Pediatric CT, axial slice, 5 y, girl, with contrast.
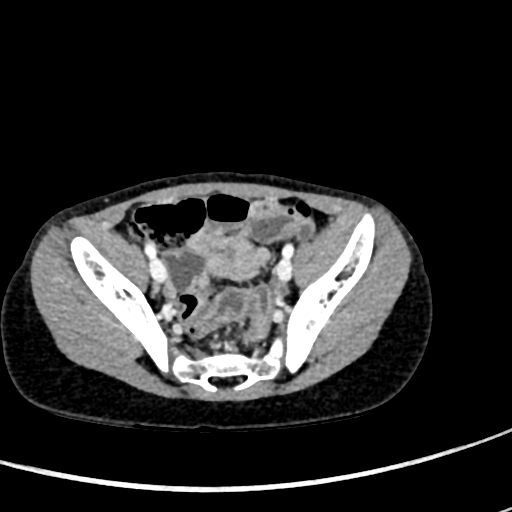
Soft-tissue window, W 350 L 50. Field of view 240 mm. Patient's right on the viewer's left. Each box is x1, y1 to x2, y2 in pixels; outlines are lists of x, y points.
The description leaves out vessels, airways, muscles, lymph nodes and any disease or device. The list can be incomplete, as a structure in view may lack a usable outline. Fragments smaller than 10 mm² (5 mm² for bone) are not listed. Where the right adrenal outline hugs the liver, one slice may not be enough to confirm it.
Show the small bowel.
Outline [213, 193, 273, 200, 283, 206, 281, 213, 255, 215, 247, 222, 249, 235, 270, 251, 269, 262, 259, 274, 243, 281, 234, 282, 213, 276, 201, 288, 179, 291, 173, 285, 163, 260, 178, 258, 189, 240, 207, 226, 208, 197].
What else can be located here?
- Large bowel: outline [189, 197, 205, 200, 207, 220, 198, 232, 186, 240, 177, 256, 162, 256, 151, 240, 141, 242, 128, 235, 128, 224, 137, 207, 150, 203, 175, 203]; outline [270, 280, 286, 282, 288, 292, 275, 298, 270, 328, 263, 339, 250, 343, 244, 341, 243, 333, 250, 326, 249, 317, 226, 323, 199, 339, 192, 339, 185, 332, 175, 302, 180, 293, 195, 292, 208, 287, 217, 291, 226, 286, 254, 288]; x1=249 y1=200 x2=314 y2=243
- Bone: outline [76, 238, 87, 240, 142, 293, 166, 339, 165, 370, 156, 364, 141, 342, 85, 282, 72, 256, 71, 244]; outline [278, 341, 281, 344, 282, 353, 279, 357, 276, 376, 263, 376, 247, 387, 239, 387, 247, 379, 245, 374, 239, 373, 210, 376, 207, 380, 213, 387, 213, 390, 207, 390, 194, 380, 182, 378, 173, 368, 176, 359, 180, 356, 194, 360, 202, 356, 212, 357, 234, 354, 264, 361, 273, 345]; outline [366, 215, 373, 221, 373, 243, 367, 266, 334, 308, 304, 360, 292, 371, 288, 368, 285, 358, 288, 323, 292, 310, 305, 289, 337, 261, 355, 228]
- Body surface (skin): outline [210, 171, 274, 174, 356, 192, 380, 202, 399, 218, 423, 259, 433, 306, 427, 346, 407, 383, 387, 402, 364, 415, 316, 425, 260, 431, 157, 431, 118, 427, 62, 417, 31, 404, 19, 392, 1, 363, 0, 306, 1, 292, 39, 228, 57, 212, 102, 194, 157, 178]